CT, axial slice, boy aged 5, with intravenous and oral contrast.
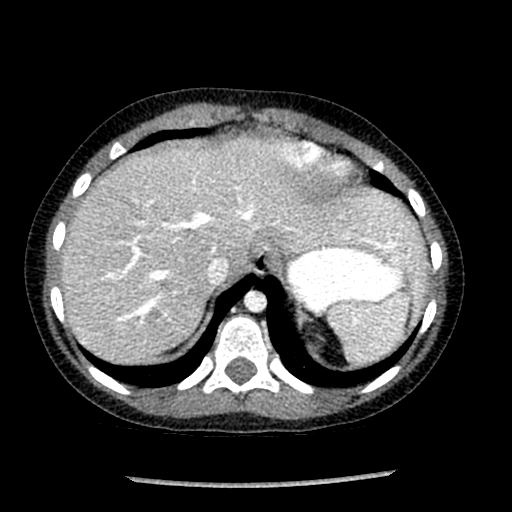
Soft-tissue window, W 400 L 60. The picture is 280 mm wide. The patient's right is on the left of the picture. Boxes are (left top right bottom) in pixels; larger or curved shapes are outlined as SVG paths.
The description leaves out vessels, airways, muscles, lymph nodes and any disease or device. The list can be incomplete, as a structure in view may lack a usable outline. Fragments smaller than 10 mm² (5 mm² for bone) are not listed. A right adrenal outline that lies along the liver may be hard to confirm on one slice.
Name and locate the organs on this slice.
- Vertebral canal: (227 358 255 382)
- Right lung: outline M249 276L252 280L249 288L226 311L217 324L209 348L192 371L179 381L155 387L131 383L107 373L91 361V356L113 366L131 368L160 366L179 360L200 340L214 316L220 296Z; outline M166 130H195L196 132L188 137H169L166 139H160L144 147L139 146V144L142 141L153 134L163 132Z
- Left lung: outline M268 276L273 278L278 288L281 309L292 339L318 366L331 372L348 374L375 366L390 358L401 348H404L403 352L387 368L362 381L345 385H320L301 379L286 366L270 337L267 315L268 297L262 288V282Z; (372 172 395 192)
- Heart: outline M286 139L314 142L352 159L363 171L361 180L350 189L325 199L314 200L303 197L282 173L271 153L272 146L276 142Z
- Esophagus: (252 249 271 275)
- Liver: outline M226 141L244 142L261 149L303 202L357 203L378 213L396 234L403 260L399 262L372 249L342 242L295 247L259 241L244 272L213 290L198 323L182 340L163 351L132 361L113 362L100 357L75 334L64 295V249L77 209L103 177L127 160L164 148L206 146Z
- Spleen: outline M399 292H405L409 300L405 326L399 339L389 350L374 359L365 362L348 361L338 334L327 320L329 310L342 303L380 304Z
- Stomach: outline M329 245L349 246L379 256L396 268L403 282L393 294L382 300L337 301L322 315H317L306 308L291 288L286 277V265L301 252Z
- Left adrenal: (295 301 312 330)
- Bone: (50 287 64 320); (53 223 65 249); (73 174 90 196); outline M91 367L97 369L110 377L128 392L125 394L120 393L100 383L91 374Z; (110 142 125 158); outline M206 357H208L212 362V367L208 373L192 386L185 389H180L179 385L200 366L204 358Z; outline M238 317L248 318L259 328L260 337L267 353L266 367L270 376L279 385L276 392L261 387L240 389L236 392L223 386L217 387L208 393L203 390L216 368L215 351L221 332L229 321Z with a hole M239 355L251 360L258 370L249 381L241 386L234 383L224 373V368L229 361Z; outline M276 357L282 366L291 375L309 386L311 390L307 393H303L297 390L270 369V364Z; outline M394 367H397L398 370L391 379L370 391H363L377 378Z; (376 163 381 169); (408 190 425 215); (421 301 436 331); (431 242 442 269)
- Body surface (skin): outline M196 87L283 90L335 102L382 131L418 166L437 194L453 224L461 249V307L451 336L434 366L410 393L388 409L361 421L308 433L249 436L207 431L178 433L133 424L106 413L74 389L52 362L36 328L24 279L28 234L44 195L74 151L111 115L151 95Z